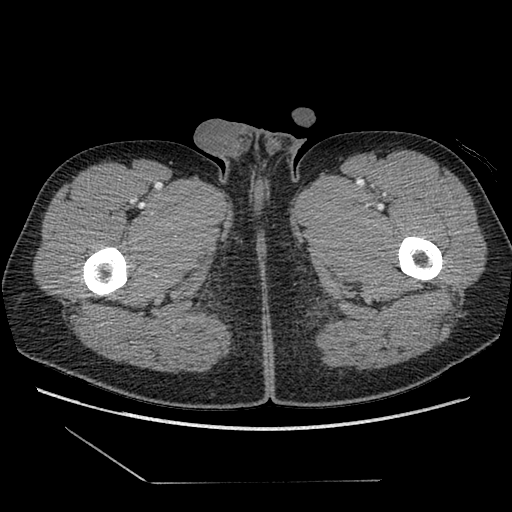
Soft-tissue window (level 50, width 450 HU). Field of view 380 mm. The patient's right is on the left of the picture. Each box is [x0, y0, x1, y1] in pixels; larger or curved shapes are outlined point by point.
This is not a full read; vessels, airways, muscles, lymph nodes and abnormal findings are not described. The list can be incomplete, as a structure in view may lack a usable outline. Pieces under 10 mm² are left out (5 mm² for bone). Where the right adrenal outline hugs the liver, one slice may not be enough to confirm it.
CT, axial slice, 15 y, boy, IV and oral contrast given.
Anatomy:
| Label | Position |
|---|---|
| Gonad (testis) | outline 213,119 232,122 239,125 243,129 243,145 235,156 229,157 210,153 196,142 195,134 198,127 203,123 |
| Bones | outline 104,248 115,248 123,256 127,266 126,279 124,284 113,291 106,294 98,294 93,292 86,285 83,277 83,268 85,262 91,255; outline 410,236 428,240 440,251 443,261 441,269 434,277 430,279 418,279 408,275 400,267 398,250 402,241 |
| Skin surface | outline 208,120 227,120 272,132 290,133 305,146 350,132 406,132 433,140 457,154 479,182 511,242 510,292 495,340 468,360 403,393 366,403 313,409 273,403 226,411 162,407 111,393 24,355 12,332 1,292 1,276 47,179 71,157 103,144 130,140 189,144 198,127; outline 299,109 306,109 312,115 311,122 306,126 299,126 294,122 293,115 |